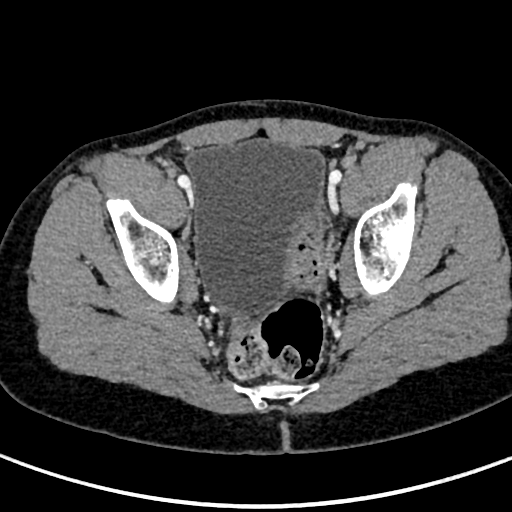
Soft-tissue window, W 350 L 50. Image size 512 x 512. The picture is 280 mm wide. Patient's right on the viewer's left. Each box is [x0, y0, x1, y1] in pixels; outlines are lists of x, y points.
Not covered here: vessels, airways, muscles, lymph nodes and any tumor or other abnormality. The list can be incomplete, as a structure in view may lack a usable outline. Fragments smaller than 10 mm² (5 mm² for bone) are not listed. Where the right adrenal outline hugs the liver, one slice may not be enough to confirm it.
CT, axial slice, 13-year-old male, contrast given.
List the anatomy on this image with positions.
[{"structure": "large intestine", "location": ["outline 243,319 248,319 253,325 265,354 266,365 264,371 258,377 242,382 238,381 227,367 225,346 231,325", "outline 317,213 321,219 323,232 327,286 319,293 303,292 294,287 292,280 291,264 294,241 302,223"], "area": "12.9 cm²"},
{"structure": "urinary bladder", "location": ["outline 253,138 266,138 322,153 323,194 317,211 305,217 295,229 286,291 260,311 235,317 220,310 202,284 195,244 194,184 185,156 198,148"], "area": "54.0 cm²"},
{"structure": "rectum", "location": ["outline 294,294 317,299 323,306 327,322 326,352 321,369 312,379 302,382 281,381 267,375 268,356 255,322 262,312"], "area": "15.0 cm²"},
{"structure": "bones", "location": ["outline 110,199 128,200 143,218 163,228 173,239 178,259 178,283 175,295 170,301 160,301 151,296 130,271 106,204", "outline 314,384 318,385 317,388 309,391 296,401 292,396 263,396 260,398 261,401 258,403 257,407 245,392 237,391 234,388 235,385 241,388 259,391 260,388 263,386 301,386 302,387 296,391 297,394 301,394 310,390 311,386", "outline 401,183 408,183 416,188 409,255 399,277 389,288 371,294 364,288 357,273 354,257 355,230 360,218 371,208 386,201"]},
{"structure": "skin surface", "location": ["outline 260,98 301,100 374,117 427,122 450,132 510,177 510,402 450,427 384,445 324,455 246,459 176,453 77,431 33,413 1,391 1,231 28,193 61,160 89,142 153,126 207,106"]}]